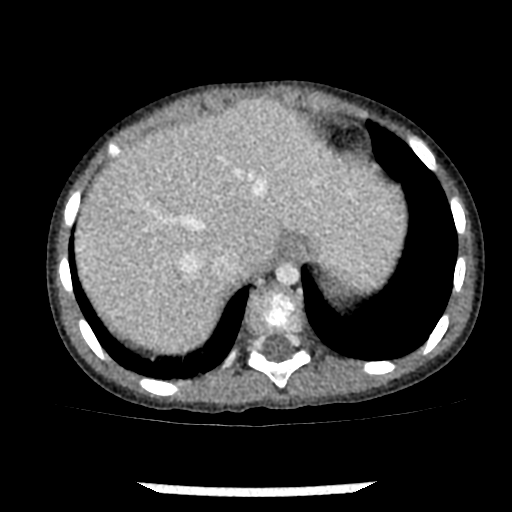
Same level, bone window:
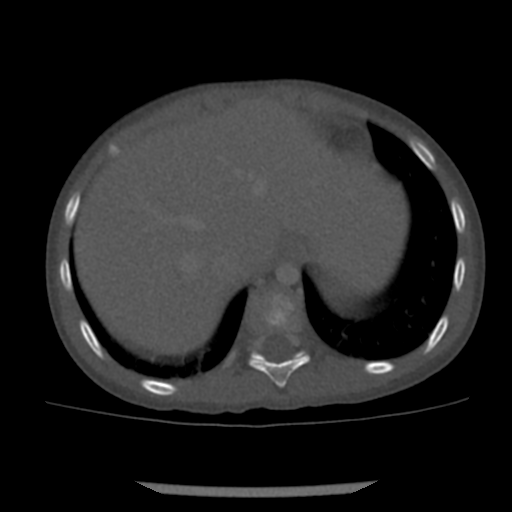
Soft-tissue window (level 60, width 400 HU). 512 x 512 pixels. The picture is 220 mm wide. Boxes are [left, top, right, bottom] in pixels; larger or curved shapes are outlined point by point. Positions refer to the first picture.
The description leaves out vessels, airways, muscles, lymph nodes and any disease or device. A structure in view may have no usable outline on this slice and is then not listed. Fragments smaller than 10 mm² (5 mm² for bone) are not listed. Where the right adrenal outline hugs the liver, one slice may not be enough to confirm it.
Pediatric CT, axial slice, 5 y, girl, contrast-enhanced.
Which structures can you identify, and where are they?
Right lung: outline 75,275 93,313 111,338 126,351 152,364 177,366 183,365 194,357 199,362 209,349 208,345 230,301 243,289 246,289 247,296 235,338 225,356 216,365 206,371 201,370 198,366 195,373 186,377 155,377 139,373 120,364 100,342 76,297
Liver: outline 247,99 266,99 295,107 308,119 322,145 333,151 344,164 369,168 384,182 397,186 406,207 405,231 400,245 397,248 354,249 326,264 317,256 307,235 284,229 277,237 271,263 261,271 253,273 246,270 241,256 233,250 212,259 211,269 217,278 225,282 225,293 210,332 196,346 171,353 120,337 95,309 76,264 76,229 93,181 104,168 146,135 163,128 206,120
Spinal canal: [263, 334, 290, 361]
Esophagus: [278, 231, 299, 257]
Left lung: outline 369,123 398,138 433,175 445,195 457,239 451,289 439,318 423,342 402,355 387,359 355,357 331,347 315,331 308,318 303,283 305,273 323,303 334,314 357,322 376,311 379,306 376,302 394,280 402,263 412,222 410,202 402,182 376,158
Spleen: [331, 250, 398, 292]
Heart: [341, 147, 368, 165]
Bones: [60, 260, 71, 289]; [64, 193, 79, 223]; [80, 321, 102, 356]; [141, 379, 175, 395]; outline 253,352 257,352 267,360 276,363 288,360 299,352 304,352 309,359 307,362 295,369 288,376 285,383 282,386 280,386 276,384 265,373 256,369 250,364 249,360; [266, 295, 292, 326]; [365, 362, 392, 373]; [411, 139, 435, 168]; [425, 317, 447, 351]; [451, 200, 465, 231]; [454, 259, 465, 289]
Skin surface: outline 258,80 305,80 354,92 406,118 439,147 465,184 481,229 483,287 475,322 460,349 438,370 408,387 366,401 228,414 165,411 136,405 106,390 80,367 64,344 54,321 48,294 47,251 56,203 68,177 87,150 129,113 185,88